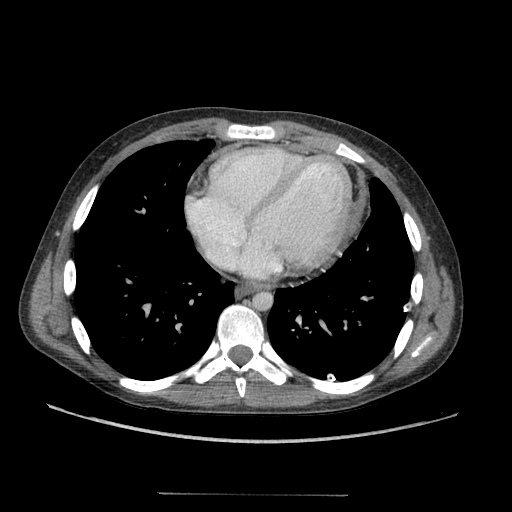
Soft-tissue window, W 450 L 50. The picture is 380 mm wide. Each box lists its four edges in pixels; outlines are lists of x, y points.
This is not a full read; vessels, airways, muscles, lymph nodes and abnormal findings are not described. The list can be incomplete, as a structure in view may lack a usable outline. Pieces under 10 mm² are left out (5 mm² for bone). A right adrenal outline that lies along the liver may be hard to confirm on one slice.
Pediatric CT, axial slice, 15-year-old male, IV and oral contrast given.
Structures:
The spinal canal is at left=227, top=344, right=253, bottom=365. The right lung is at outline (186, 140) (210, 140) (213, 146) (185, 183) (185, 229) (195, 251) (219, 276) (219, 283) (233, 284) (233, 300) (219, 312) (213, 336) (197, 360) (156, 379) (137, 379) (122, 373) (100, 355) (78, 314) (75, 302) (76, 241) (99, 190) (120, 163) (144, 148) with a hole (142, 206) (146, 209) (144, 216) (133, 210) with a hole (124, 276) (134, 284) (132, 286) (126, 284) (123, 281) with a hole (191, 297) (194, 304) (189, 306) (187, 301) with a hole (146, 301) (152, 303) (147, 320) (139, 308) with a hole (175, 313) (184, 324) (179, 336) (173, 328). Left lung: outline (374, 178) (393, 197) (411, 249) (413, 272) (407, 300) (401, 307) (405, 317) (391, 348) (376, 365) (350, 379) (338, 379) (331, 371) (324, 378) (316, 377) (283, 359) (274, 348) (268, 332) (274, 295) (281, 288) (296, 288) (319, 278) (343, 256) (372, 213) (370, 183) with a hole (364, 294) (374, 298) (362, 302) (358, 298) with a hole (298, 313) (302, 315) (302, 324) (310, 327) (310, 334) (301, 330) (293, 320) with a hole (318, 317) (327, 324) (333, 337) (319, 326) with a hole (344, 318) (348, 321) (345, 332) (341, 321). Heart: outline (254, 143) (333, 156) (349, 175) (352, 197) (345, 233) (333, 254) (308, 273) (256, 281) (224, 271) (207, 260) (188, 229) (186, 194) (196, 177) (215, 159). Esophagus at left=234, top=284, right=256, bottom=298. Bones: left=63, top=261, right=75, bottom=294; outline (73, 318) (77, 319) (81, 323) (87, 334) (89, 340) (88, 352) (86, 352) (82, 348) (75, 336) (72, 328); outline (94, 187) (96, 187) (96, 191) (87, 215) (82, 223) (77, 228) (74, 229) (73, 222) (76, 212) (84, 198); outline (173, 376) (176, 377) (171, 382) (170, 385) (153, 392) (139, 392) (125, 387) (120, 382) (124, 378) (148, 382); outline (237, 305) (251, 310) (259, 319) (262, 328) (262, 343) (267, 342) (270, 345) (290, 372) (285, 375) (283, 383) (277, 384) (250, 367) (239, 371) (226, 366) (202, 382) (198, 382) (193, 373) (186, 375) (185, 373) (203, 358) (213, 342) (220, 344) (218, 336) (220, 317) (226, 309) with a hole (237, 344) (246, 345) (253, 352) (252, 358) (241, 368) (227, 356) (228, 350) with a hole (219, 349) (222, 354) (198, 372) (200, 364) (214, 356) with a hole (260, 349) (282, 370) (278, 370) (261, 357) (258, 354); left=227, top=124, right=274, bottom=138; left=236, top=378, right=245, bottom=396; outline (366, 375) (372, 375) (373, 377) (363, 387) (346, 394) (332, 394) (324, 392) (317, 389) (314, 386) (314, 382) (311, 379) (326, 382) (333, 381) (339, 383) (348, 382); outline (340, 144) (343, 144) (358, 154) (363, 159) (363, 161) (359, 162) (338, 154) (336, 150); outline (409, 320) (412, 322) (412, 330) (403, 349) (395, 356) (394, 347) (396, 340) (402, 328); outline (406, 214) (408, 214) (414, 221) (420, 234) (421, 245) (418, 250) (413, 246) (408, 236) (404, 222) (404, 217); left=411, top=274, right=422, bottom=303; outline (427, 338) (430, 339) (418, 351) (417, 355) (413, 356) (412, 353). Skin surface: outline (210, 106) (301, 112) (337, 120) (380, 139) (411, 166) (447, 228) (457, 255) (463, 293) (459, 336) (448, 357) (430, 376) (361, 407) (335, 413) (174, 413) (135, 407) (114, 399) (59, 366) (29, 342) (19, 319) (22, 288) (52, 213) (80, 164) (103, 141) (134, 122) (162, 112).